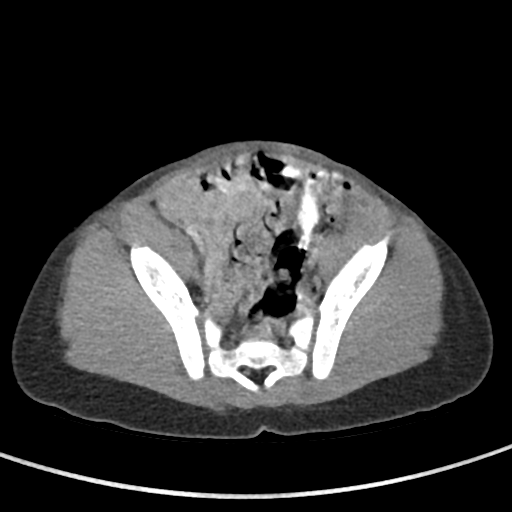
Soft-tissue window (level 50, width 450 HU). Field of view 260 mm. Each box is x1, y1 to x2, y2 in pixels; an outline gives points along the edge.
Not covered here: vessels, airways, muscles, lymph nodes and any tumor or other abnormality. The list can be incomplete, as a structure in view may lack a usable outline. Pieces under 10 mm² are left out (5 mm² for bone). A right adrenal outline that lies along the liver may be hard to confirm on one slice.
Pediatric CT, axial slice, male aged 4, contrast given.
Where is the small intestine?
Outline [258, 150, 293, 156, 337, 172, 341, 177, 321, 198, 320, 211, 325, 226, 317, 241, 305, 247, 292, 223, 280, 228, 267, 246, 261, 277, 239, 298, 231, 322, 225, 326, 211, 315, 204, 302, 204, 240, 195, 230, 179, 227, 165, 218, 156, 207, 155, 195, 177, 174]; 42.1 cm².
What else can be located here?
Large intestine: outline [288, 225, 294, 227, 304, 248, 315, 246, 318, 249, 303, 311, 272, 334, 236, 331, 232, 328, 232, 321, 240, 299, 261, 280, 270, 243]; outline [343, 178, 349, 179, 361, 190, 362, 200, 359, 211, 354, 218, 345, 225, 336, 227, 324, 219, 322, 214, 322, 200, 329, 190]; 17.8 cm²
Bones: outline [145, 246, 172, 268, 183, 282, 198, 312, 194, 319, 201, 342, 204, 365, 203, 374, 197, 379, 190, 376, 184, 365, 169, 322, 144, 291, 135, 274, 131, 262, 131, 250, 133, 247]; outline [307, 313, 313, 322, 307, 347, 301, 350, 306, 355, 306, 361, 299, 373, 282, 376, 268, 387, 264, 382, 277, 369, 275, 365, 260, 367, 238, 365, 235, 369, 257, 387, 256, 390, 252, 390, 232, 377, 219, 376, 212, 371, 208, 362, 212, 348, 207, 342, 205, 333, 207, 319, 219, 329, 218, 347, 223, 351, 233, 351, 248, 341, 267, 341, 289, 352, 297, 347, 290, 329]; outline [385, 238, 387, 238, 386, 254, 383, 265, 372, 285, 352, 310, 342, 330, 328, 374, 319, 379, 313, 373, 313, 350, 321, 317, 319, 307, 326, 291, 333, 279, 364, 245, 372, 246]
Skin surface: outline [235, 136, 286, 137, 351, 164, 407, 205, 455, 250, 481, 294, 493, 336, 489, 368, 471, 392, 430, 411, 349, 430, 261, 435, 248, 439, 183, 440, 144, 435, 81, 419, 44, 405, 23, 391, 11, 366, 12, 337, 32, 283, 58, 241, 104, 201, 158, 166, 203, 144]